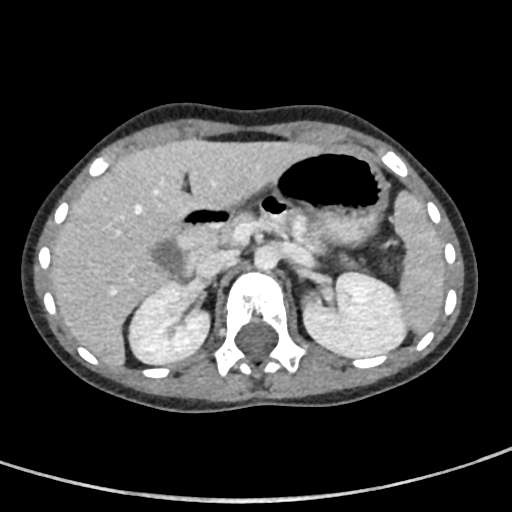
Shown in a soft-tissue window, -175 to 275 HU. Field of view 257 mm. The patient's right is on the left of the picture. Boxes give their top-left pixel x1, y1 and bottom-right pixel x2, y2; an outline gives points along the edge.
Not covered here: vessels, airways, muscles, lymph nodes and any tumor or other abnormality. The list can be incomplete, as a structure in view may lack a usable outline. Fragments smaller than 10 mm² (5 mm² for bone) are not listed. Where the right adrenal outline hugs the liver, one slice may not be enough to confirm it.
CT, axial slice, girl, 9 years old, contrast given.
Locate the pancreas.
Outline [244, 212, 249, 212, 254, 217, 254, 219, 238, 223, 233, 230, 230, 242, 228, 244, 223, 245, 221, 242, 221, 238, 225, 227, 237, 215]; x1=338 y1=251 x2=372 y2=275.
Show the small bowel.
Outline [268, 193, 277, 196, 301, 210, 320, 231, 332, 240, 332, 245, 321, 256, 316, 257, 306, 247, 295, 241, 281, 226, 261, 215, 259, 203].
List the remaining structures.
Vertebral canal: outline [253, 321, 263, 321, 269, 324, 275, 330, 278, 337, 275, 346, 268, 354, 263, 357, 253, 357, 244, 353, 237, 346, 234, 340, 239, 329, 245, 324]
Liver: outline [175, 140, 298, 142, 321, 149, 287, 163, 267, 184, 239, 204, 189, 209, 181, 217, 172, 236, 147, 246, 148, 256, 169, 280, 135, 305, 124, 318, 121, 325, 123, 362, 119, 367, 112, 367, 78, 339, 60, 311, 52, 282, 52, 246, 72, 204, 94, 179, 134, 152]
Gallbladder: outline [167, 238, 172, 238, 179, 241, 184, 251, 185, 271, 183, 279, 181, 281, 174, 279, 168, 275, 148, 252, 148, 248, 151, 245]
Spleen: outline [405, 189, 418, 199, 427, 212, 443, 249, 441, 304, 435, 322, 425, 333, 408, 329, 398, 294, 407, 250, 394, 230, 394, 212, 396, 196]
Stomach: outline [331, 150, 351, 151, 368, 158, 379, 168, 387, 184, 387, 204, 378, 228, 368, 241, 357, 247, 339, 244, 302, 209, 276, 194, 271, 186, 276, 176, 295, 160]
Duodenum: outline [197, 207, 233, 208, 235, 215, 224, 226, 220, 237, 220, 244, 202, 254, 197, 261, 193, 277, 186, 277, 186, 254, 182, 243, 174, 237, 174, 234, 184, 215, 191, 209]
Large bowel: outline [394, 250, 402, 250, 404, 253, 401, 270, 398, 277, 388, 275, 380, 267, 381, 256, 386, 252]
Right kidney: outline [171, 282, 178, 283, 185, 293, 184, 314, 199, 308, 208, 313, 208, 330, 200, 346, 189, 355, 160, 365, 146, 363, 132, 350, 129, 327, 142, 303]
Left kidney: outline [348, 272, 377, 279, 395, 292, 403, 310, 406, 331, 401, 342, 392, 350, 370, 357, 348, 357, 322, 346, 307, 331, 302, 310, 304, 292, 314, 289, 325, 307, 334, 306, 338, 278]
Bone: x1=39 y1=247 x2=50 y2=268; x1=44 y1=293 x2=55 y2=314; x1=55 y1=203 x2=68 y2=223; x1=78 y1=347 x2=97 y2=364; x1=89 y1=158 x2=108 y2=176; x1=143 y1=368 x2=168 y2=378; outline [248, 274, 269, 276, 280, 288, 288, 335, 304, 350, 294, 371, 289, 371, 270, 355, 278, 343, 279, 336, 255, 307, 251, 310, 250, 319, 240, 327, 233, 339, 243, 357, 238, 359, 224, 375, 218, 370, 215, 353, 226, 339, 227, 302, 230, 290, 242, 275]; x1=240 y1=363 x2=250 y2=374; x1=265 y1=362 x2=279 y2=372; x1=353 y1=355 x2=386 y2=368; x1=382 y1=151 x2=407 y2=176; x1=416 y1=332 x2=433 y2=350; x1=427 y1=202 x2=440 y2=223; x1=445 y1=243 x2=455 y2=263; x1=445 y1=290 x2=456 y2=314
Body surface (skin): outline [179, 102, 241, 109, 305, 104, 329, 106, 363, 118, 407, 149, 454, 202, 475, 255, 475, 303, 467, 325, 450, 350, 421, 375, 357, 401, 320, 407, 262, 405, 204, 413, 167, 411, 117, 397, 87, 383, 63, 364, 39, 334, 24, 300, 22, 254, 32, 221, 53, 187, 103, 137, 145, 110]